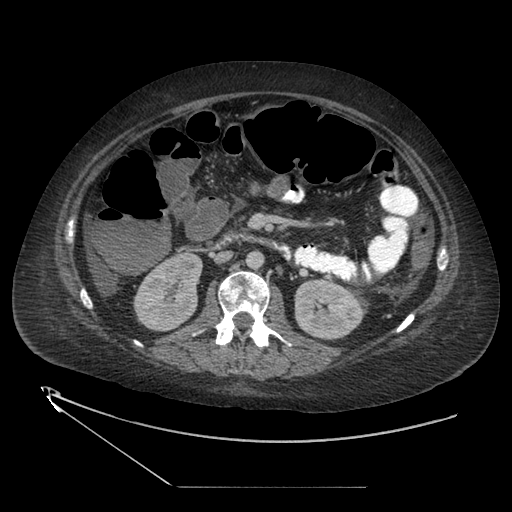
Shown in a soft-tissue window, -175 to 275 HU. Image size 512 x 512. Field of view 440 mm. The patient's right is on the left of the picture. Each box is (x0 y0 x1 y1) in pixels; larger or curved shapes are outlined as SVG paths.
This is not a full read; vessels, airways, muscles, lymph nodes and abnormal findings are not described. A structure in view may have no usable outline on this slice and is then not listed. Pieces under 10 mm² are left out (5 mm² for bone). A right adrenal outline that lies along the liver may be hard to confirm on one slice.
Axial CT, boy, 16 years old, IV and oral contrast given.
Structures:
Spinal canal: (234 310 252 328)
Duodenum: outline M231 231L246 232L265 238L289 243L293 250V256L291 260L288 261L273 250L263 245L248 241H233L220 248L204 252L192 251L187 249L188 246L210 244Z; 8.3 cm²
Small intestine: outline M205 108L217 113L222 126L238 121L244 152L238 157L227 155L218 140L200 145L203 155L189 178L200 187L197 198L216 195L228 201L231 208L223 227L211 238L197 242L186 235L181 223L172 215L162 187L158 162L148 146V137L160 126L181 129L191 114Z; (251 175 305 206); outline M383 148H389L395 153L401 178L416 191L419 199V206L409 220L405 249L396 265L375 283L366 286L348 283L298 265L294 261L296 248L305 242L347 256L357 263L365 257L369 241L382 230L380 193L383 187L368 172Z; 101.4 cm²
Large intestine: outline M133 148L144 151L155 163L157 180L168 207L171 246L162 258L141 271L121 274L109 267L94 249L88 220L102 207L99 189L108 167L118 155Z; outline M294 98H302L326 112L368 127L379 144L370 164L353 177L321 186L304 182L297 170L276 175L266 168L245 142L241 122L260 106L279 105Z; (411 211 432 271); 127.2 cm²
Right kidney: outline M181 253L195 254L202 263L196 283L197 304L191 315L176 327L167 331H154L147 328L137 317L133 307L134 297L144 279L155 267Z; 28.9 cm²
Left kidney: outline M313 279L338 284L349 291L360 305L362 318L357 326L347 334L335 339H323L311 335L298 325L295 318L296 290L304 282Z; 23.9 cm²
Bones: (65 220 73 243); (80 289 91 307); outline M239 271L256 274L266 281L269 289L270 307L263 313L264 323L291 345L273 334H269L268 344L262 347L257 346L248 333L254 320L247 311L234 314L232 320L235 328L232 331L231 339L225 345L221 346L215 342L218 333L216 325L224 316L218 297L220 284L232 273Z; outline M410 314L413 315V319L411 322L400 331H396V329Z; (437 248 447 269)
Skin surface: outline M231 60L302 62L353 74L400 100L435 137L477 207L499 278V313L493 336L482 355L458 377L404 401L324 415L287 409L206 407L132 391L110 381L65 369L38 356L22 340L12 314L14 270L36 206L62 160L100 117L142 86L185 68Z